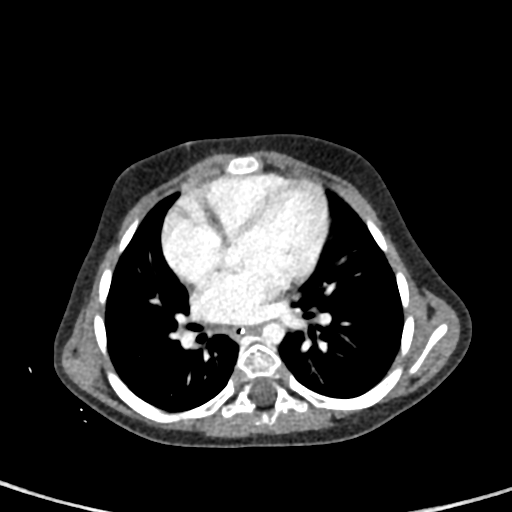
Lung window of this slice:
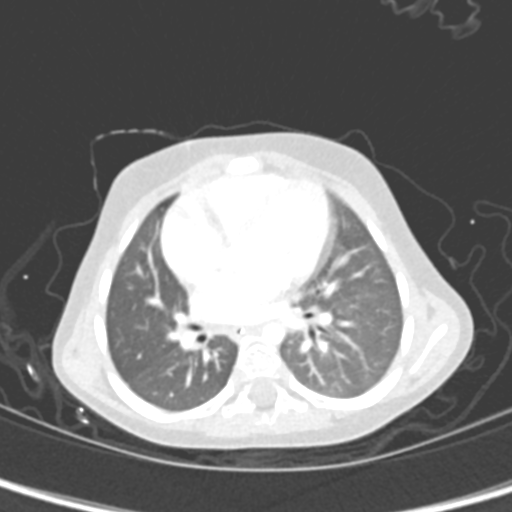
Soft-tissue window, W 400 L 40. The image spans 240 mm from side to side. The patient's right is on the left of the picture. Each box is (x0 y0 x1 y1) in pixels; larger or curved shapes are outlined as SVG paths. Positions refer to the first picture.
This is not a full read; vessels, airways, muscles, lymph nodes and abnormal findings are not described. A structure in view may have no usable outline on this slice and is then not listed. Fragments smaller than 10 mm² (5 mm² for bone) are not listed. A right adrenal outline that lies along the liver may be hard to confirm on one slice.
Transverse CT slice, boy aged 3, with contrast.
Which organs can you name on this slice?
Right lung, heart, esophagus, vertebral canal and left lung.
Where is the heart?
Outline M265 173L311 181L322 189L328 224L315 265L288 301L265 321L230 324L196 319L191 314L188 288L164 255L162 233L167 214L183 195L216 178L230 174Z.
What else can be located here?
Right lung: outline M172 195L175 197L161 223L159 244L165 262L187 292V309L173 313L177 325L167 336L184 350L201 351L204 362L212 356L207 341L199 340L201 335L208 339L223 335L237 345V357L225 385L207 401L181 411L158 407L128 386L112 362L106 334V304L116 266L148 213Z
Esophagus: (230 326 258 337)
Vertebral canal: outline M257 382H266L274 388L276 396L271 405L261 407L257 405L251 398V390Z
Left lung: outline M328 191L337 193L354 209L385 254L395 275L404 314L399 351L390 369L369 390L349 398L328 397L302 385L278 353V346L287 332H305L308 328L307 321L291 303L314 269L326 238Z with a hole M319 313H326L330 321L325 325L316 324L313 319Z
Bone: (94 317 105 349); (100 271 111 300); outline M111 375H114L135 396L161 413L169 416H179L205 404L219 394L229 383L232 384L233 391L219 408L207 415L201 417H180L172 421H157L139 413L126 403L112 386L109 379Z; (120 224 135 247); (223 391 253 416); (229 158 257 173); outline M255 342L262 343L271 349L279 360V364L274 371L269 375H257L251 377L238 365L241 351L250 344Z; (276 389 306 411); outline M395 370H399L400 375L391 389L378 401L358 409H332L320 407L310 402L290 385V380L292 378L305 388L319 395L328 398L345 400L356 398L365 394L382 382Z; (369 223 386 248); (397 274 408 304); (402 318 413 351); outline M442 325L446 327L445 332L428 350L419 366L413 371L412 367L424 352L430 337L434 331Z
Body surface (skin): outline M260 134H299L327 140L359 154L375 169L414 240L463 303L471 326L467 349L452 372L426 396L375 429L347 440L307 446L241 448L184 447L152 441L96 412L63 383L54 363V344L62 316L110 191L127 168L185 142Z